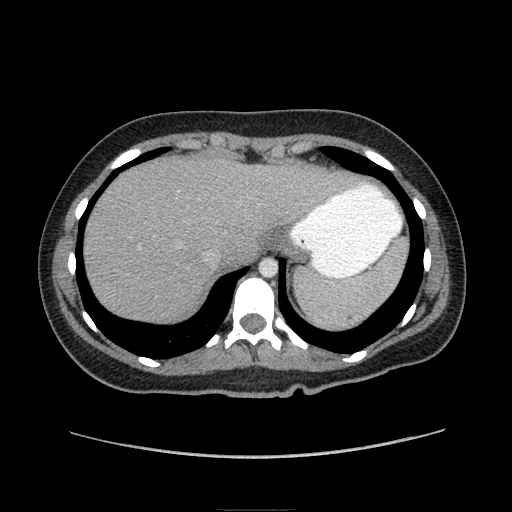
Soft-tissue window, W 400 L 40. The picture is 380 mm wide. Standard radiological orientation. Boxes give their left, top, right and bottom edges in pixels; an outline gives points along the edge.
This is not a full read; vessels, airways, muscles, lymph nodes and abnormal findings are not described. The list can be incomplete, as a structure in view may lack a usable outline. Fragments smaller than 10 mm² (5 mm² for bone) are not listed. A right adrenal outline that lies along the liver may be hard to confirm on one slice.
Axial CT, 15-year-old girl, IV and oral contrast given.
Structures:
Right lung: outline (84, 216) (80, 244) (85, 279) (97, 303) (118, 318) (153, 326) (176, 326) (200, 311) (214, 285) (223, 276) (244, 270) (235, 282) (227, 312) (213, 334) (195, 349) (159, 358) (133, 353) (107, 337) (86, 310) (76, 278) (76, 248); left=136, top=150, right=159, bottom=162
Liver: outline (168, 154) (209, 155) (249, 164) (297, 160) (359, 175) (320, 199) (289, 225) (269, 232) (252, 257) (231, 265) (216, 276) (203, 301) (191, 315) (176, 322) (155, 323) (116, 315) (103, 305) (86, 274) (84, 243) (90, 214) (113, 180) (125, 170)
Spinal canal: left=240, top=314, right=266, bottom=333
Esophagus: left=250, top=262, right=257, bottom=270
Left lung: outline (325, 146) (354, 152) (390, 172) (411, 201) (423, 231) (423, 269) (411, 304) (386, 333) (350, 353) (332, 351) (310, 343) (291, 327) (278, 301) (281, 273) (287, 301) (303, 321) (325, 332) (352, 330) (378, 310) (398, 287) (410, 254) (410, 226) (400, 200) (381, 179) (349, 169) (327, 155) (322, 150)
Stomach: outline (359, 177) (372, 177) (384, 185) (400, 204) (404, 224) (381, 255) (364, 270) (349, 277) (331, 277) (314, 268) (310, 255) (295, 246) (289, 232) (316, 206)
Spleen: outline (401, 236) (408, 240) (401, 275) (388, 296) (367, 317) (353, 327) (339, 330) (320, 327) (307, 317) (296, 297) (292, 280) (295, 269) (306, 266) (315, 274) (335, 281) (354, 278) (371, 268) (392, 242)
Skeleton: left=67, top=253, right=75, bottom=273; left=75, top=198, right=87, bottom=218; left=83, top=312, right=96, bottom=330; outline (134, 149) (139, 151) (139, 153) (135, 157) (116, 167) (112, 167) (112, 164) (117, 158) (125, 152); left=139, top=357, right=158, bottom=367; left=207, top=335, right=218, bottom=346; outline (249, 278) (262, 280) (272, 291) (274, 311) (271, 326) (273, 333) (281, 342) (279, 349) (273, 347) (271, 342) (265, 338) (260, 338) (254, 344) (247, 339) (239, 338) (226, 347) (224, 342) (233, 329) (233, 310) (236, 292) (239, 286) with a hole (250, 312) (258, 313) (267, 322) (260, 332) (253, 335) (246, 332) (239, 324) (239, 319); outline (277, 318) (279, 318) (306, 344) (305, 348) (301, 348) (292, 343) (288, 333) (283, 328) (278, 327) (275, 324); left=344, top=351, right=365, bottom=362; outline (367, 151) (371, 151) (378, 154) (385, 159) (393, 168) (389, 169) (373, 161) (366, 154); left=402, top=305, right=415, bottom=324; left=414, top=199, right=425, bottom=217; left=424, top=249, right=430, bottom=270
Outer skin contour: outline (299, 108) (351, 112) (383, 125) (405, 141) (438, 180) (455, 214) (465, 259) (463, 308) (446, 345) (424, 361) (369, 379) (316, 393) (282, 397) (134, 393) (106, 385) (85, 372) (55, 335) (44, 309) (38, 281) (38, 252) (46, 220) (56, 197) (80, 160) (110, 132) (144, 116) (187, 110) (257, 112)